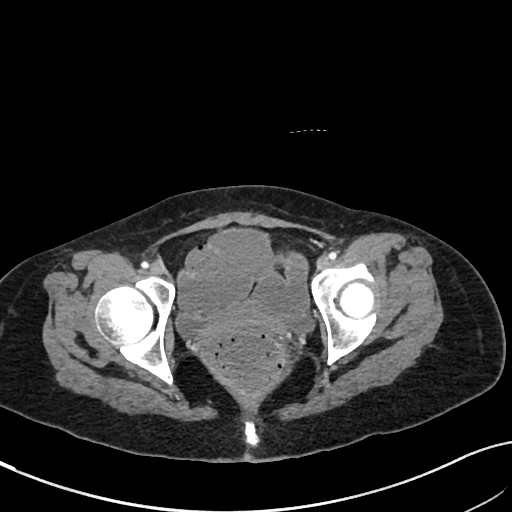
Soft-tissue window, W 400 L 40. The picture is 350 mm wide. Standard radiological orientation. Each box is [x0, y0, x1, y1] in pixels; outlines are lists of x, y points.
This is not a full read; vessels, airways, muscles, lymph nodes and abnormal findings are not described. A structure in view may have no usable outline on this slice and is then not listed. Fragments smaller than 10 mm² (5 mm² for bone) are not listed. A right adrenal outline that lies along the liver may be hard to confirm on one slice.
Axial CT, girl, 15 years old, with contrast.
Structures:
| Structure | Location |
|---|---|
| Large intestine | outline 230,228 261,231 270,238 275,250 290,248 307,258 306,285 310,298 307,312 302,315 280,312 281,321 278,321 250,307 231,309 215,318 212,315 200,317 178,307 177,277 188,253 205,244 216,232; 44.3 cm² |
| Urinary bladder | [175, 311, 213, 340]; [280, 314, 314, 333]; 5.7 cm² |
| Rectum | outline 237,328 256,329 270,334 281,342 289,358 276,383 252,399 240,396 220,381 203,362 197,350 198,342; 21.3 cm² |
| Uterus and cervix | outline 242,309 252,309 262,313 273,321 283,325 287,330 286,334 277,336 258,328 233,327 215,335 198,339 198,337 207,331 221,315 227,312; 6.2 cm² |
| Right femoral head | outline 119,287 129,287 137,291 145,299 152,311 152,322 148,330 138,340 128,344 116,344 110,341 99,330 95,319 98,302 107,292; 12.1 cm² |
| Left femoral head | [340, 282, 374, 317]; 4.7 cm² |
| Other bones | outline 150,277 159,278 171,284 174,288 173,300 163,331 163,348 171,375 170,382 163,380 149,370 127,359 118,347 138,341 149,330 151,332 154,331 158,325 160,314 157,306 146,293 140,293 134,288 137,282; [246, 424, 256, 443]; outline 357,264 362,264 372,279 370,281 357,278 352,283 345,283 336,292 333,305 339,312 352,318 363,318 373,314 375,322 360,344 330,363 328,362 328,331 314,300 312,281 326,269 351,268 |
| Skin surface | outline 241,185 289,188 349,208 384,214 420,228 458,251 485,282 501,317 505,359 496,382 473,399 413,427 373,435 328,451 265,463 206,463 137,455 80,439 0,407 1,275 36,254 171,196 |